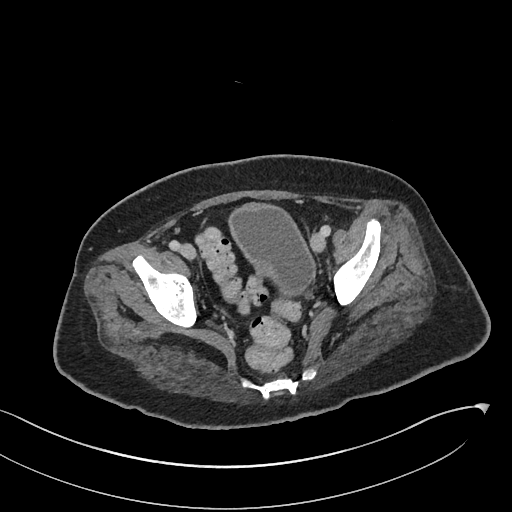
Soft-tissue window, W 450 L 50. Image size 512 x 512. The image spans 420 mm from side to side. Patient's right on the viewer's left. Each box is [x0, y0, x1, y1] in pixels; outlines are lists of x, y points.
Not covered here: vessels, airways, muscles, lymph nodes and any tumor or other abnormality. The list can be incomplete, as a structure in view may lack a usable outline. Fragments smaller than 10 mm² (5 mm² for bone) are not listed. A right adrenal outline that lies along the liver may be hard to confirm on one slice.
Axial CT, 15 y, boy, contrast given.
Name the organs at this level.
Large intestine, urinary bladder and rectum.
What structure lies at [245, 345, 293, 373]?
Rectum.
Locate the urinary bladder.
Outline 258,202 284,209 309,248 315,271 311,284 300,293 281,295 273,283 246,258 232,237 228,226 231,212 240,206.
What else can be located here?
Large intestine: outline 212,225 229,239 230,249 235,256 234,262 238,267 236,274 242,278 244,286 256,269 265,277 264,285 270,292 301,303 302,312 298,321 287,323 291,337 285,346 273,349 252,343 248,324 257,314 268,313 269,299 259,307 254,306 248,315 240,315 235,310 236,305 222,297 218,284 212,279 211,272 194,242 196,234
Bones: outline 139,255 160,273 175,273 186,278 192,288 196,313 196,318 192,325 186,327 175,324 165,318 155,308 141,278 132,265 134,259; outline 277,380 290,380 292,382 297,382 295,392 292,393 287,388 273,389 269,392 269,395 266,398 258,389 247,385 245,386 243,384 244,382 247,382 255,386 263,386 267,383 274,382; [303, 372, 315, 379]; outline 372,220 377,221 380,225 380,249 376,264 359,293 349,303 341,304 338,301 335,292 333,278 337,271 359,251 365,237 367,223
Skin surface: outline 270,154 319,156 364,164 389,172 414,188 465,268 485,307 489,334 481,347 460,361 404,385 353,399 336,409 294,421 235,429 196,429 177,425 97,397 65,377 54,361 54,336 76,256 89,228 117,202 160,178 195,166